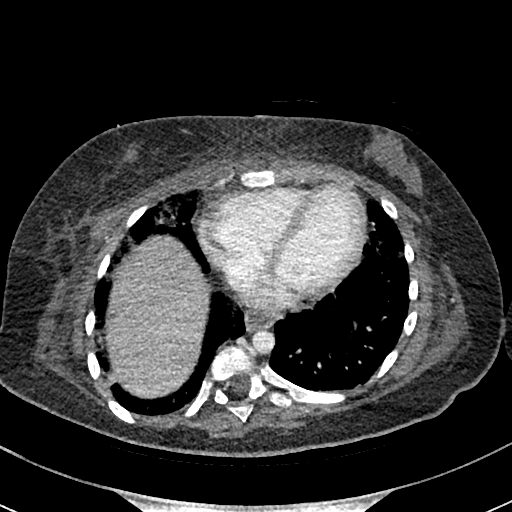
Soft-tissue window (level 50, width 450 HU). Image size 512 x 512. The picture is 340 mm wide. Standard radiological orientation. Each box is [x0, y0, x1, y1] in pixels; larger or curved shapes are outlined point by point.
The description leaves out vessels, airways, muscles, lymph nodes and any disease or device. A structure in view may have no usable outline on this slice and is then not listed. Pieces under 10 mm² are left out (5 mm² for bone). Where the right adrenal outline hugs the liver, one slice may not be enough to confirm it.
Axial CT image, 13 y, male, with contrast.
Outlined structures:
[{"structure": "spinal canal", "location": ["outline 237,379 243,379 247,382 247,391 242,396 234,394 231,390 233,383"]},
{"structure": "right lung", "location": ["outline 100,281 106,282 109,285 105,308 101,317 97,310 94,300 96,288", "[101, 359, 106, 367]", "outline 215,294 223,295 229,308 242,313 245,329 239,336 233,339 228,338 218,345 194,396 179,408 165,413 138,413 122,405 114,394 116,385 140,400 157,400 170,397 190,379 202,355 212,309 212,297", "outline 184,201 193,201 195,203 195,207 187,222 191,227 195,241 205,261 207,270 203,268 191,250 177,235 168,231 152,231 139,241 132,236 132,228 148,211 152,213 153,225 156,228 160,226 166,228 175,228 178,224 178,209"]},
{"structure": "left lung", "location": ["outline 371,202 380,206 393,221 403,243 402,255 409,274 409,301 401,332 394,347 363,383 343,389 307,389 286,379 270,366 270,356 276,343 274,325 287,314 311,309 332,293 361,262 374,225 367,211"]},
{"structure": "heart", "location": ["outline 329,187 351,190 363,208 363,243 349,272 324,291 284,305 261,305 235,293 200,243 198,229 206,215 220,204 250,192 270,188 311,191"]},
{"structure": "esophagus", "location": ["outline 253,306 271,307 276,310 278,315 271,326 268,328 257,330 249,330 247,328 245,319 246,312 250,307"]},
{"structure": "liver", "location": ["outline 155,234 173,236 192,256 207,280 209,306 192,372 170,393 143,398 130,393 114,372 106,343 105,321 112,281 120,262 143,240"]},
{"structure": "skeleton", "location": ["[85, 312, 95, 334]", "outline 90,353 92,353 95,356 99,366 99,373 96,378 94,378 91,375 87,363 88,355", "[97, 255, 109, 277]", "outline 110,401 116,402 124,408 130,414 133,421 131,423 127,422 118,417 110,409 108,404", "[127, 206, 146, 226]", "outline 204,381 206,383 211,383 207,391 208,393 206,399 193,414 187,416 186,412 200,393", "outline 229,348 241,349 247,356 247,360 249,362 248,368 247,367 244,369 235,369 233,371 234,372 225,379 215,379 212,371 212,365 214,360 221,352", "[214, 390, 227, 403]", "[230, 406, 251, 421]", "outline 263,171 270,171 273,173 273,183 264,186 250,186 244,183 249,179 248,177 243,180 242,179 242,177 245,174 250,172", "outline 254,375 259,377 265,390 255,398 251,398 249,396 249,392 251,388 251,378", "outline 266,366 268,366 277,375 296,386 313,392 340,394 343,396 343,399 338,402 326,404 298,401 290,394 290,390 288,388 275,385 265,378 261,370", "[271, 394, 290, 405]", "outline 394,351 397,353 394,362 381,376 378,377 378,373 384,360 390,353", "[382, 200, 396, 217]", "[404, 244, 413, 261]", "[404, 311, 416, 334]", "[408, 280, 417, 299]"]},
{"structure": "outer skin contour", "location": ["outline 259,114 329,118 383,126 401,132 418,146 455,187 489,244 503,296 511,308 510,355 500,355 473,386 430,419 354,443 277,457 204,457 131,445 56,417 2,388 1,293 6,281 10,248 32,200 62,162 96,135 131,122 168,116"]}]